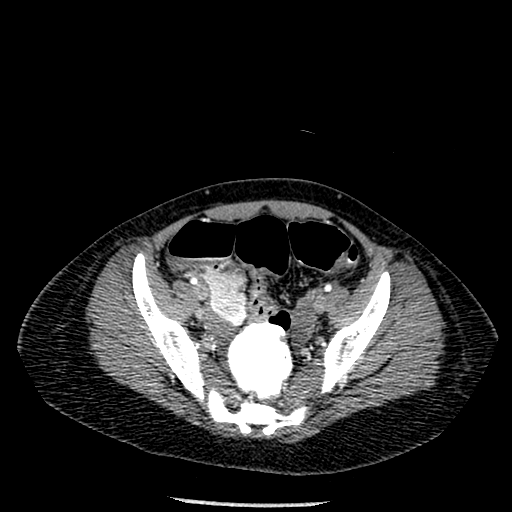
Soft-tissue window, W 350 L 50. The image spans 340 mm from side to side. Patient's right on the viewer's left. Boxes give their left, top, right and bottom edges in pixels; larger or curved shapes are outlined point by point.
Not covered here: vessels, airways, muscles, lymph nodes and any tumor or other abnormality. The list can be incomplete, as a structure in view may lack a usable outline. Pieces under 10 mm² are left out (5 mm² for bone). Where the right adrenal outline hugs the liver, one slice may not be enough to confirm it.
Axial CT, female aged 10, contrast-enhanced.
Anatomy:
| Structure | Location |
|---|---|
| Small intestine | left=199, top=260, right=247, bottom=326 |
| Large intestine | outline (263, 213) (290, 221) (329, 222) (343, 230) (358, 251) (356, 264) (348, 269) (323, 273) (292, 261) (284, 276) (267, 280) (268, 296) (288, 309) (291, 316) (287, 338) (291, 371) (279, 393) (269, 400) (256, 399) (239, 390) (229, 378) (222, 360) (224, 344) (249, 317) (250, 278) (246, 267) (234, 258) (227, 258) (198, 262) (172, 271) (165, 258) (168, 241) (191, 219) (238, 222) |
| Gonads (ovaries) | outline (206, 305) (233, 328) (232, 334) (227, 339) (223, 339) (209, 328) (204, 322) (202, 317) (202, 309); left=292, top=297, right=315, bottom=348 |
| Skeleton | outline (140, 254) (145, 262) (147, 282) (158, 309) (166, 317) (177, 322) (197, 347) (198, 371) (203, 381) (202, 398) (190, 391) (174, 373) (156, 345) (140, 312) (132, 285) (134, 262); outline (212, 391) (220, 397) (224, 407) (232, 414) (237, 413) (243, 404) (262, 404) (272, 408) (276, 413) (282, 416) (288, 416) (295, 410) (302, 408) (304, 410) (303, 418) (297, 424) (278, 427) (270, 434) (264, 433) (263, 430) (265, 426) (262, 423) (250, 423) (248, 425) (250, 429) (249, 432) (244, 433) (235, 423) (217, 421) (212, 416) (208, 406) (208, 396); outline (384, 273) (389, 276) (389, 300) (385, 313) (361, 355) (346, 372) (345, 379) (337, 381) (325, 391) (323, 383) (326, 371) (324, 363) (326, 348) (338, 331) (352, 324) (363, 313) (380, 277) |
| Outer skin contour | outline (250, 178) (298, 178) (324, 184) (352, 196) (425, 246) (482, 306) (495, 330) (493, 349) (467, 399) (432, 439) (388, 461) (345, 473) (317, 476) (262, 473) (147, 453) (67, 417) (43, 397) (22, 359) (18, 335) (31, 304) (55, 274) (103, 234) (150, 208) (198, 188) |